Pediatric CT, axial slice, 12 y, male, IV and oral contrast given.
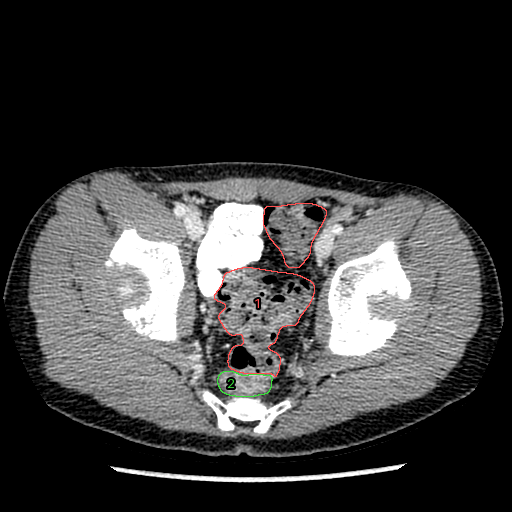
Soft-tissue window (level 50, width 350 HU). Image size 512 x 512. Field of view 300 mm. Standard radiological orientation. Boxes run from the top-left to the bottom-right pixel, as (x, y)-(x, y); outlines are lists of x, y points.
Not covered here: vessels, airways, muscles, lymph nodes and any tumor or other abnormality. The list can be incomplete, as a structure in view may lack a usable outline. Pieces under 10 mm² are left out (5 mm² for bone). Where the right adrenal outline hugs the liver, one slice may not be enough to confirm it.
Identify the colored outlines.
1: large intestine
2: rectum
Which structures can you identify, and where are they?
Small intestine: outline (229, 202) (262, 207) (260, 235) (263, 247) (258, 260) (226, 271) (219, 286) (208, 297) (201, 292) (197, 282) (196, 255) (214, 218) (214, 210)
Large intestine: outline (242, 267) (293, 273) (314, 285) (312, 299) (298, 322) (283, 326) (275, 342) (268, 347) (280, 357) (276, 376) (243, 373) (228, 366) (231, 348) (240, 345) (243, 339) (240, 334) (229, 334) (223, 327) (218, 315) (225, 305) (214, 299) (214, 294) (226, 272); outline (295, 203) (316, 204) (326, 210) (326, 215) (311, 243) (308, 257) (299, 267) (288, 267) (281, 252) (266, 232) (263, 225) (263, 214) (266, 206)
Rectum: (217, 371)-(272, 396)
Right femoral head: (118, 285)-(131, 297)
Other bones: outline (128, 229) (134, 229) (143, 239) (173, 243) (177, 247) (184, 282) (177, 301) (176, 337) (173, 340) (155, 339) (139, 333) (124, 317) (125, 309) (138, 309) (145, 304) (151, 293) (147, 283) (149, 280) (138, 267) (127, 262) (122, 266) (118, 265) (113, 260) (111, 265) (106, 265) (111, 259) (110, 253) (115, 243) (124, 230); outline (206, 391) (225, 405) (235, 399) (248, 398) (257, 400) (266, 409) (269, 409) (286, 400) (289, 402) (290, 406) (279, 413) (263, 433) (254, 431) (260, 423) (259, 419) (243, 420) (232, 416) (229, 416) (228, 419) (233, 425) (233, 428) (230, 430) (223, 430) (218, 426) (218, 417) (215, 411) (203, 398) (203, 394); outline (388, 241) (393, 242) (394, 252) (411, 290) (406, 299) (400, 298) (396, 292) (389, 294) (385, 289) (380, 292) (381, 295) (367, 295) (367, 310) (371, 320) (375, 317) (393, 320) (395, 330) (382, 346) (363, 355) (334, 353) (329, 347) (333, 320) (328, 308) (331, 280) (342, 264) (366, 256)
Skin surface: outline (206, 162) (297, 164) (372, 180) (410, 184) (434, 194) (454, 209) (478, 234) (491, 256) (503, 309) (497, 339) (470, 392) (431, 417) (380, 439) (338, 451) (284, 459) (204, 457) (152, 449) (76, 423) (55, 410) (37, 388) (22, 359) (2, 298) (14, 254) (31, 218) (53, 193) (90, 172) (117, 166) (173, 166)